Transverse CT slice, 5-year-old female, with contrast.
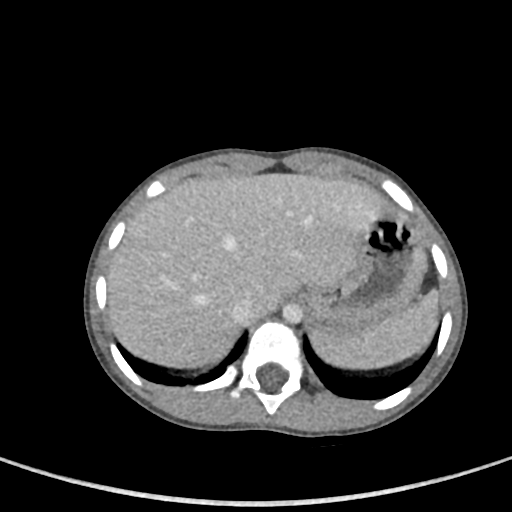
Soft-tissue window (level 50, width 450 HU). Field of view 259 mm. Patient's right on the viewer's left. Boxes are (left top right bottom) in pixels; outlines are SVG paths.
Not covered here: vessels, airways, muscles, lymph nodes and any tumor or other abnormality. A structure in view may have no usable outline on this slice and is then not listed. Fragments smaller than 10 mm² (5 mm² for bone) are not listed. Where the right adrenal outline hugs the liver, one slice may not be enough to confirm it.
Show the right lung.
Outline M129 358L145 368H148L161 374H165L172 378L182 380L183 382L180 384L163 383L147 379L134 369L128 361Z; outline M242 339L244 340V344L241 352L232 361L225 364L222 373L212 379L203 380L206 376L210 375L226 361L237 344Z.
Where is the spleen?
Outline M434 286L438 287L439 293L435 323L425 342L413 354L384 367L351 370L328 363L314 350L310 337L312 331L339 338L362 336L405 311Z.
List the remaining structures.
- Vertebral canal: (257 362 286 391)
- Left lung: outline M308 351L313 355L317 363L330 374L345 379L365 380L369 382L385 378L391 380L414 366L428 353L429 356L421 370L404 387L383 397L366 399L363 397H346L329 389L308 360Z
- Liver: outline M278 173L361 184L392 201L401 211H382L368 221L357 259L336 285L301 287L285 302L245 327L226 353L214 362L200 367H174L131 353L117 339L110 325L107 284L113 256L135 213L150 200L193 177L238 178Z
- Stomach: outline M383 213L401 216L421 235L426 270L417 294L395 315L361 333L335 335L312 327L310 309L301 297V291L308 287H337L356 266L368 225Z
- Bone: (96 278 105 306); (109 223 124 248); outline M113 346L117 349L136 375L139 380V383H135L132 381L120 369L112 354Z; (148 182 163 196); (197 367 235 391); outline M268 322L281 324L292 332L297 341L298 360L301 366L299 387L271 413L266 409L254 389L240 387L243 363L252 337L262 325Z with a hole M268 361L281 364L289 372V377L282 390L275 395L261 393L258 390L259 385L255 376L256 369Z; (376 389 409 409); outline M386 181L392 182L405 193L411 202L412 206L410 209H406L400 205L386 191L383 187V184Z; (432 246 447 275); (438 315 451 351)
- Body surface (skin): outline M304 147L344 150L388 168L414 191L440 225L459 262L467 298L465 331L451 367L439 384L412 409L385 425L353 435L307 438L262 430H202L178 425L152 413L127 395L107 374L94 353L86 330L84 283L90 256L102 228L135 187L156 170L178 159L225 148L275 151Z